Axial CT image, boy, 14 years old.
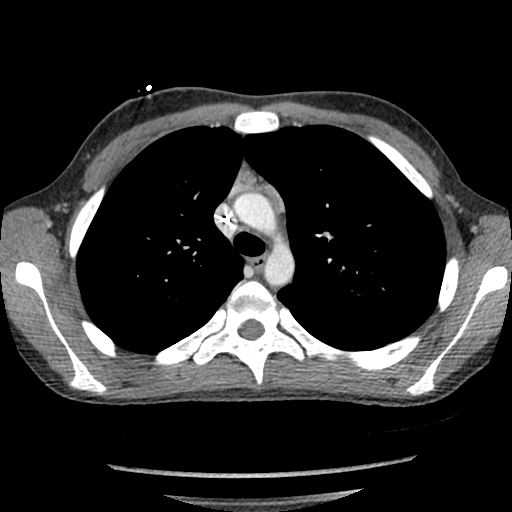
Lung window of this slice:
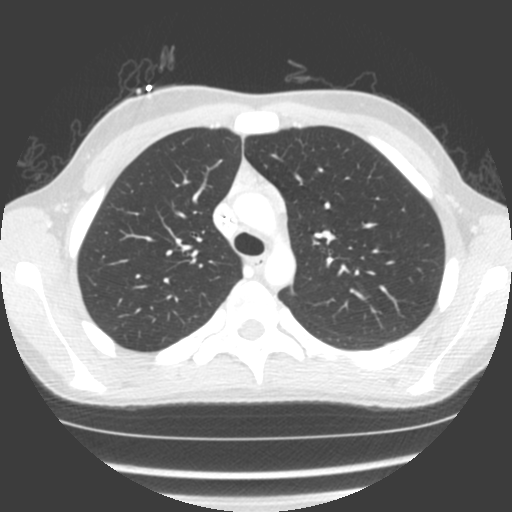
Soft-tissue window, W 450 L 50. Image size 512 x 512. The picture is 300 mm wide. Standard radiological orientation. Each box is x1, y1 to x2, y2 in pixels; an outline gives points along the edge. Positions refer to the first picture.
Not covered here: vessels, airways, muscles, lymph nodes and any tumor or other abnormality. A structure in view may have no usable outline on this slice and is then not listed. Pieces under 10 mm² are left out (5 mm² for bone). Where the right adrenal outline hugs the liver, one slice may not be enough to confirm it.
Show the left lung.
Outline [306, 126, 340, 128, 370, 144, 426, 198, 441, 225, 445, 261, 431, 312, 406, 335, 372, 349, 341, 349, 317, 338, 278, 298, 278, 293, 294, 282, 296, 272, 296, 258, 288, 235, 286, 204, 280, 192, 246, 159, 246, 138, 252, 134] with a hole [325, 229, 334, 236, 329, 242, 313, 235]; about 102.3 cm² on this slice.
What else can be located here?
- Right lung: outline [200, 126, 227, 128, 240, 136, 237, 172, 227, 194, 213, 210, 212, 217, 215, 227, 241, 257, 242, 277, 213, 314, 188, 335, 158, 351, 126, 349, 103, 331, 86, 309, 78, 283, 78, 252, 108, 190, 125, 167, 164, 136] with a hole [177, 237, 190, 248, 182, 250, 175, 241]; about 91.6 cm² on this slice
- Spinal canal: x1=238 y1=318 x2=264 y2=341
- Esophagus: x1=249 y1=256 x2=265 y2=272
- Skeleton: outline [20, 262, 28, 262, 37, 268, 41, 278, 45, 301, 56, 327, 76, 357, 85, 366, 93, 378, 105, 388, 101, 392, 91, 389, 83, 389, 71, 384, 75, 376, 75, 370, 73, 367, 74, 365, 66, 346, 53, 330, 49, 322, 42, 299, 33, 288, 19, 283, 15, 278, 16, 266]; outline [100, 190, 103, 190, 103, 193, 99, 204, 75, 253, 71, 255, 70, 236, 74, 223, 83, 207]; outline [83, 322, 87, 322, 93, 325, 111, 340, 114, 354, 112, 356, 103, 353, 93, 344, 84, 329, 82, 324]; outline [250, 281, 257, 282, 269, 293, 278, 313, 282, 308, 286, 309, 311, 336, 338, 351, 331, 353, 330, 358, 324, 353, 309, 355, 279, 320, 275, 327, 298, 345, 303, 357, 299, 359, 285, 351, 271, 351, 263, 363, 259, 383, 250, 367, 228, 351, 219, 351, 202, 364, 194, 360, 198, 348, 177, 363, 160, 362, 158, 355, 162, 351, 205, 326, 221, 309, 226, 313, 234, 303, 231, 297, 235, 288] with a hole [248, 318, 259, 320, 265, 329, 253, 341, 237, 334, 239, 325] with a hole [224, 322, 226, 325, 219, 333, 201, 341, 217, 331]; x1=235 y1=112 x2=277 y2=132; outline [409, 338, 417, 338, 417, 343, 415, 346, 397, 362, 381, 369, 369, 370, 363, 368, 358, 364, 358, 362, 352, 355, 352, 353, 354, 352, 377, 350]; outline [370, 138, 378, 139, 396, 150, 424, 179, 431, 190, 431, 195, 428, 196, 423, 193, 373, 143]; outline [497, 266, 505, 268, 507, 272, 507, 280, 504, 286, 488, 292, 477, 303, 466, 324, 465, 329, 443, 354, 437, 364, 432, 378, 433, 387, 420, 393, 414, 394, 410, 392, 408, 388, 420, 380, 430, 365, 453, 340, 474, 303, 484, 275, 489, 269]; x1=439 y1=259 x2=458 y2=310
- Outer skin contour: outline [178, 86, 243, 94, 357, 92, 386, 100, 422, 124, 444, 150, 461, 178, 510, 215, 510, 300, 493, 350, 482, 368, 447, 396, 410, 407, 323, 400, 106, 405, 68, 399, 43, 383, 23, 359, 1, 299, 1, 214, 14, 201, 51, 182, 93, 128, 115, 107, 136, 96]